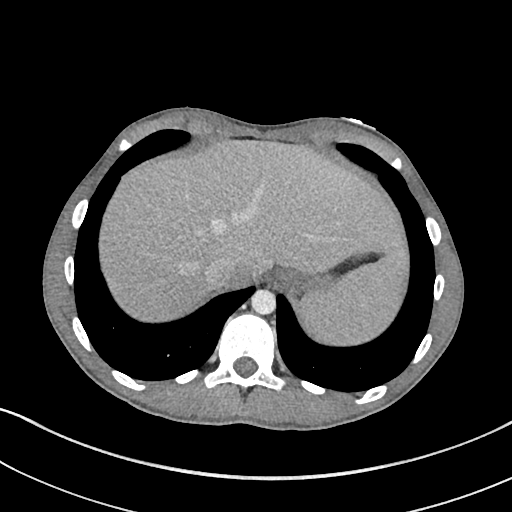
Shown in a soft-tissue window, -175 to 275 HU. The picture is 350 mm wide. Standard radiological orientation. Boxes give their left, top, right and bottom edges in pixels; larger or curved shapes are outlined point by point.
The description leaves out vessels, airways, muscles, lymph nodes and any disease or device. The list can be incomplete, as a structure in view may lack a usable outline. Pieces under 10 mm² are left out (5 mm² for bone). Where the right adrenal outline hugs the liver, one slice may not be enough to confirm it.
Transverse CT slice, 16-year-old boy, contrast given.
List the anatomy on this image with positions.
Right lung: outline (161, 130) (180, 130) (187, 133) (188, 138) (121, 174) (101, 214) (97, 231) (97, 262) (109, 295) (117, 307) (136, 322) (168, 324) (193, 314) (217, 296) (247, 288) (253, 290) (224, 321) (211, 354) (198, 367) (167, 379) (139, 379) (113, 367) (92, 344) (78, 316) (74, 256) (80, 227) (102, 179) (127, 150); area 58.7 cm²
Liver: outline (226, 140) (273, 141) (305, 146) (370, 183) (389, 204) (401, 230) (407, 260) (405, 277) (396, 261) (378, 251) (352, 255) (314, 274) (276, 263) (259, 273) (226, 283) (173, 319) (148, 321) (129, 314) (113, 295) (100, 260) (101, 226) (116, 189) (129, 172) (140, 166) (198, 152); area 171.5 cm²
Vertebral canal: left=234, top=356, right=256, bottom=376
Esophagus: left=268, top=267, right=289, bottom=284; area 1.5 cm²
Left lung: outline (342, 144) (355, 144) (370, 150) (400, 174) (423, 215) (433, 248) (435, 271) (427, 329) (410, 361) (389, 380) (359, 391) (323, 387) (293, 373) (280, 353) (276, 330) (277, 298) (281, 295) (291, 307) (301, 330) (312, 341) (335, 348) (360, 346) (387, 330) (406, 298) (410, 283) (410, 247) (400, 211) (378, 175) (345, 155) (338, 147); area 53.6 cm²
Stomach: outline (293, 270) (302, 276) (314, 276) (330, 271) (333, 273) (334, 277) (331, 281) (323, 285) (306, 289) (301, 293) (297, 294) (293, 291) (290, 285) (290, 279); area 3.0 cm²
Spleen: outline (382, 258) (396, 263) (404, 286) (399, 307) (388, 325) (374, 337) (356, 344) (329, 344) (314, 338) (302, 322) (301, 300) (310, 293) (335, 284) (361, 266); area 29.3 cm²
Bone: left=64, top=256, right=73, bottom=283; left=72, top=200, right=87, bottom=227; outline (74, 318) (78, 319) (87, 336) (90, 348) (88, 350) (82, 345) (73, 330) (72, 322); outline (113, 371) (120, 372) (128, 376) (137, 384) (140, 384) (144, 387) (140, 390) (136, 390) (121, 384) (112, 374); left=120, top=140, right=130, bottom=149; left=176, top=370, right=197, bottom=383; outline (245, 314) (262, 319) (274, 332) (271, 372) (284, 382) (279, 389) (259, 384) (243, 386) (230, 381) (218, 383) (212, 387) (206, 386) (204, 379) (220, 364) (218, 348) (228, 321) with a hole (242, 355) (252, 357) (258, 365) (258, 369) (247, 378) (239, 376) (232, 367) (235, 359); left=301, top=381, right=324, bottom=394; outline (379, 386) (385, 386) (386, 388) (384, 394) (380, 398) (361, 404) (356, 402) (356, 400) (360, 399) (368, 390); left=392, top=158, right=401, bottom=168; outline (428, 334) (431, 336) (431, 343) (423, 356) (418, 361) (414, 362) (416, 352) (425, 336); left=426, top=218, right=441, bottom=244; left=434, top=275, right=444, bottom=299
Body surface (skin): outline (172, 108) (200, 108) (252, 124) (285, 124) (308, 118) (350, 118) (374, 128) (405, 154) (445, 221) (463, 276) (461, 313) (453, 336) (435, 363) (405, 394) (366, 417) (326, 429) (294, 431) (247, 423) (202, 425) (173, 421) (142, 411) (105, 390) (79, 366) (54, 329) (44, 303) (42, 272) (50, 237) (69, 197) (116, 137) (132, 123)